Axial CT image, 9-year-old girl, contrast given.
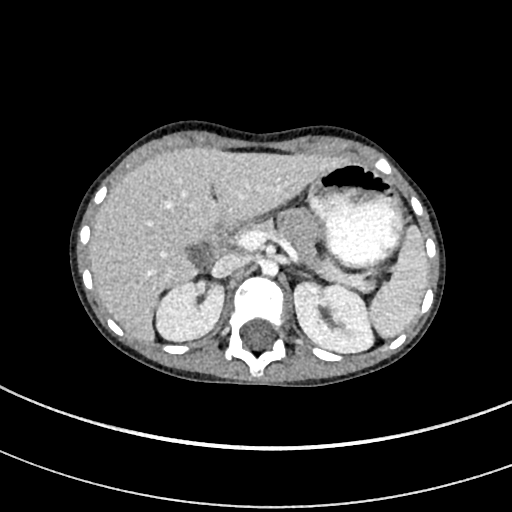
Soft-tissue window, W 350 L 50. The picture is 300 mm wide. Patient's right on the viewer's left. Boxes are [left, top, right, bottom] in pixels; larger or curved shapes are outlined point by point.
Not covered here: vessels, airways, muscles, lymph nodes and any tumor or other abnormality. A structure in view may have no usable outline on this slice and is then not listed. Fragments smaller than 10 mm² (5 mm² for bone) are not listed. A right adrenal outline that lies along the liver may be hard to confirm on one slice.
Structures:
Liver: outline 187,147 242,153 326,155 344,159 318,173 277,207 224,227 206,240 188,241 182,253 197,274 158,293 151,319 154,337 145,341 124,329 100,299 90,259 92,227 98,209 124,173 158,154
Right kidney: outline 187,281 192,281 195,285 196,303 198,305 205,298 210,282 221,284 224,293 223,303 215,325 207,333 195,339 172,341 163,337 158,331 156,311 161,300 171,289
Gallbladder: [185, 242, 212, 273]
Duodenum: outline 243,223 247,223 237,238 238,247 233,252 221,252 214,258 208,246 209,240 219,232 232,226
Spinal canal: [241, 320, 275, 350]
Pancreas: [248, 218, 274, 233]; outline 323,253 329,255 337,266 344,273 347,274 368,271 380,267 382,269 382,272 374,291 368,294 363,294 344,283 328,281 311,271 309,269 310,268 318,265 322,261 321,255
Small intestine: [277, 206, 320, 266]
Left adrenal gland: [294, 270, 316, 280]
Left kidney: outline 306,281 324,286 340,284 360,297 367,309 374,337 372,345 363,351 342,353 314,343 300,326 295,310 294,289 299,283
Stomach: outline 344,162 363,164 386,178 397,190 405,211 404,229 396,249 386,260 370,267 344,265 327,249 320,220 307,201 313,180
Spleen: outline 411,223 417,226 423,239 427,260 427,284 411,321 392,338 383,339 372,323 370,303 374,294 390,278
Bones: [80, 226, 90, 243]; [83, 270, 92, 288]; [94, 187, 106, 203]; [108, 319, 122, 335]; [164, 345, 187, 354]; outline 256,277 265,278 280,289 282,293 280,323 277,325 260,316 244,322 238,331 242,348 257,359 265,352 270,352 274,344 281,340 284,355 269,362 254,375 250,367 241,358 232,355 228,359 226,351 230,345 232,334 230,320 236,310 234,302 236,292 246,280; [313, 348, 340, 361]; [376, 159, 390, 173]; [390, 335, 405, 348]; [411, 197, 422, 214]; [421, 290, 432, 312]; [426, 239, 435, 257]
Skin surface: outline 184,120 213,122 252,132 316,125 338,126 365,136 388,153 426,196 443,241 443,291 435,315 420,339 385,367 345,381 313,387 183,379 153,369 114,346 91,320 74,285 69,255 74,218 89,187 125,150 147,133